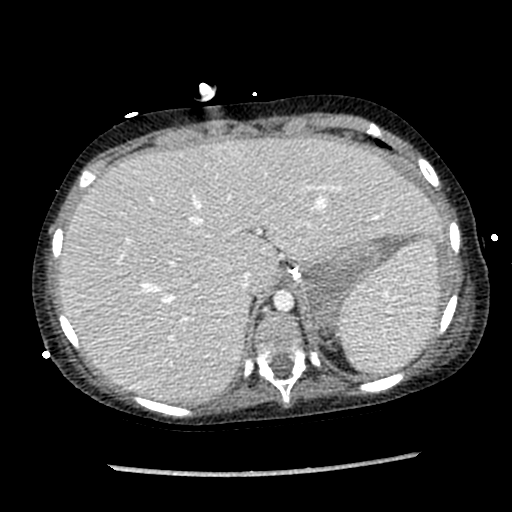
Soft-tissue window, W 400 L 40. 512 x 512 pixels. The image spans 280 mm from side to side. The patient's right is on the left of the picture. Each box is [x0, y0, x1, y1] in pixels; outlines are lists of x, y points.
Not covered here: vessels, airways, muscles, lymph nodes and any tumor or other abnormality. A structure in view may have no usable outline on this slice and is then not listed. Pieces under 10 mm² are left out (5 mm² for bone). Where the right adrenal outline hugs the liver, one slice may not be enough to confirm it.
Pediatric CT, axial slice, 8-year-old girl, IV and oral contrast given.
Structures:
[{"structure": "liver", "location": ["outline 258,137 326,139 379,155 412,182 434,206 443,226 443,241 438,243 433,236 424,233 377,235 314,263 284,257 279,261 275,282 257,291 249,300 240,359 224,391 202,401 171,403 128,389 98,368 64,307 60,262 66,233 76,210 105,172 127,160 208,142"]},
{"structure": "spinal canal", "location": ["outline 277,353 287,353 292,358 292,368 290,372 286,375 279,375 275,373 270,367 269,359 274,354"]},
{"structure": "stomach", "location": ["outline 367,241 373,241 379,246 381,259 346,292 335,314 334,334 326,333 314,322 307,287 293,283 284,271 284,264 289,260 307,268 317,268 349,247"]},
{"structure": "spleen", "location": ["outline 419,237 430,238 437,252 438,308 431,335 407,365 384,375 362,372 349,362 338,333 338,319 344,302 362,280"]},
{"structure": "bones", "location": ["[52, 229, 62, 256]", "[60, 316, 77, 346]", "[80, 171, 95, 186]", "outline 138,398 143,398 166,405 178,407 186,410 187,413 183,415 172,415 152,410 139,403", "[245, 360, 252, 374]", "outline 296,351 301,352 304,355 303,361 305,368 291,386 288,394 288,401 284,401 280,390 268,379 260,374 260,366 257,358 260,357 267,361 268,360 267,364 271,369 273,374 272,377 274,380 286,380 293,376 292,370 295,362 294,361 296,357", "[311, 352, 319, 364]", "outline 396,374 399,374 401,378 399,381 388,388 381,389 378,391 367,391 361,388 364,384", "[367, 124, 379, 135]", "[419, 160, 438, 185]", "[440, 296, 456, 331]", "[449, 223, 459, 250]"]},
{"structure": "skin surface", "location": ["outline 312,94 361,98 397,114 430,144 461,186 484,242 489,279 487,321 481,339 466,363 431,387 379,405 307,417 222,425 173,425 144,419 107,407 74,386 44,350 34,312 32,269 48,209 81,152 102,133 138,114"]}]